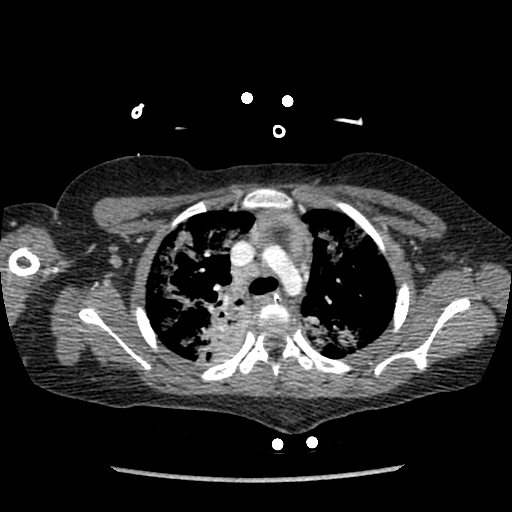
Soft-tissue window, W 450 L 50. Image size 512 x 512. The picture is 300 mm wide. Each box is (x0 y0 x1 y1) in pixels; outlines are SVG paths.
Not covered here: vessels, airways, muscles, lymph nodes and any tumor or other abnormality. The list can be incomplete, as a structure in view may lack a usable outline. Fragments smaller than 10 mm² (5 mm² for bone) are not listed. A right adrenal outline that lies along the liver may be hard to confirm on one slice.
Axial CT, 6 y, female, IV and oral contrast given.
Anatomy:
The spinal canal is at (265 334 285 353). Right lung: outline M222 209L249 212L254 221L246 232L231 231L223 242L229 256L231 280L213 287L217 297L206 305L209 322L199 333L201 343L196 347V357L188 359L170 350L158 338L145 308L146 284L151 273L172 267L179 253L192 252V237L185 228L189 218Z; (164 235 173 244). Left lung: outline M312 209H330L350 218L375 243L395 283V303L387 327L372 342L339 358L328 357L322 352L329 339L328 332L315 316L304 313L312 259V237L304 216Z with a hole M342 332L351 336L350 344L345 345L339 340Z. The thymus is at (258 210 307 233). Esophagus at (267 291 283 304). Skeleton: (9 248 39 276); outline M85 308H92L109 329L137 356L148 364L149 368L146 369L126 351L112 335L102 327L84 321L79 316V313L81 310Z; outline M140 309L145 314L149 325L153 331L155 347H152L146 341L140 331L136 318V313Z; outline M201 202L205 207L204 211L194 213L173 224L174 220L183 212Z; outline M248 332H251L256 339L261 335L263 336L262 345L267 353V357L264 360L258 359L254 363L252 368L246 373H243L237 366L232 374L227 377L217 380L205 379L204 374L211 367L222 363L224 360L232 358L239 351L245 341Z; (243 188 292 208); (261 305 289 316); outline M298 330L307 343L320 355L341 362L347 367V369L340 373H334L318 370L313 364L310 368L306 369L300 364L298 359L306 355V353L301 348L299 349V352L296 355L290 354L284 356L283 352L286 347L288 338L292 339L294 334Z; outline M339 204H347L367 220L382 239V249L375 240L339 206Z; outline M463 298H466L469 301L467 309L456 312L451 317L448 318L436 332L427 349L425 356L426 363L422 369L418 367L411 357H396L387 363L378 374L375 373L374 371L376 367L388 358L404 352L413 351L420 347L430 336L445 308L453 301Z; (394 286 409 329). Outer skin contour at outline M360 152L386 154L418 166L510 235V299L489 359L471 385L340 417L324 423L309 436L279 437L265 426L237 415L149 406L109 407L57 395L32 378L1 300V216L10 207L27 202H52L87 169L124 156L165 155L200 168L218 169L264 163H323Z.